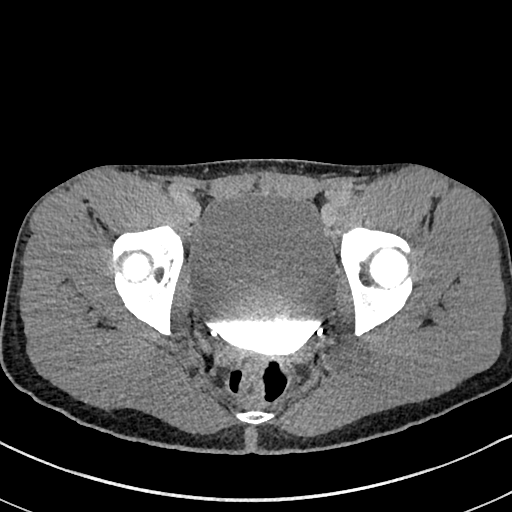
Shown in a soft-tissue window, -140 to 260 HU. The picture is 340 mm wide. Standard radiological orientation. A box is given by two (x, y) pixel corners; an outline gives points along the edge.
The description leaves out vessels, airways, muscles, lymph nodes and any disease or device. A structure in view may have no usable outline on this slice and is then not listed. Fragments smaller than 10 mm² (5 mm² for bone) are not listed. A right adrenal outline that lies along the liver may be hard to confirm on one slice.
Pediatric CT, axial slice, 15 y, male, with contrast.
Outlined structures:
| Label | Position |
|---|---|
| Right femoral head | outline (135, 252) (144, 256) (149, 263) (149, 271) (147, 275) (139, 280) (131, 279) (125, 274) (123, 270) (123, 263) (125, 259) (130, 254) |
| Urinary bladder | outline (248, 193) (288, 195) (313, 204) (337, 267) (339, 294) (333, 314) (291, 353) (261, 353) (226, 341) (202, 319) (194, 302) (189, 256) (199, 219) (212, 201) |
| Rectum | outline (258, 356) (270, 356) (281, 360) (290, 369) (293, 376) (293, 382) (288, 393) (278, 405) (272, 408) (243, 407) (232, 401) (224, 392) (224, 382) (229, 372) (241, 361) |
| Left femoral head | outline (385, 250) (393, 250) (399, 253) (406, 262) (405, 276) (402, 280) (392, 286) (382, 285) (374, 278) (372, 274) (372, 263) (375, 257) (377, 254) |
| Other bones | outline (163, 225) (169, 226) (179, 236) (183, 249) (182, 265) (170, 308) (169, 334) (161, 333) (136, 317) (125, 306) (115, 286) (117, 271) (122, 271) (134, 281) (144, 279) (150, 271) (147, 258) (138, 252) (132, 252) (124, 259) (122, 267) (116, 269) (112, 249) (115, 241) (124, 233); outline (249, 411) (260, 411) (267, 414) (272, 414) (273, 416) (265, 421) (255, 424) (242, 421) (237, 417) (237, 414); outline (355, 227) (392, 233) (404, 240) (409, 251) (406, 252) (396, 246) (380, 251) (371, 263) (371, 274) (385, 287) (395, 286) (405, 277) (409, 277) (412, 282) (411, 291) (402, 307) (385, 321) (360, 335) (355, 333) (353, 297) (341, 260) (342, 237) |
| Skin surface | outline (244, 158) (291, 158) (332, 164) (418, 164) (480, 194) (493, 207) (510, 239) (510, 385) (430, 421) (356, 445) (285, 455) (215, 455) (154, 447) (90, 429) (40, 405) (1, 372) (1, 303) (14, 246) (24, 218) (43, 195) (73, 176) (98, 166) (195, 164) |